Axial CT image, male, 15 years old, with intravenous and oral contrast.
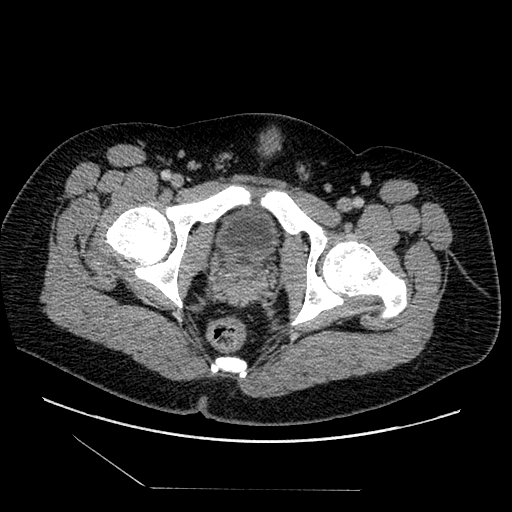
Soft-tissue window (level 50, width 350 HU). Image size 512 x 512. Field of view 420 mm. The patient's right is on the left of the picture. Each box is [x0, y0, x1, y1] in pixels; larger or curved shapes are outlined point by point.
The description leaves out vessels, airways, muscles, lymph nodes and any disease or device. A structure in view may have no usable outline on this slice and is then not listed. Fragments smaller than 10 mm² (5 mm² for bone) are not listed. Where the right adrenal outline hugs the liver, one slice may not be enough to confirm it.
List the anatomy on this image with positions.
The bladder is at outline 246,208 257,209 266,213 273,221 277,234 277,241 273,251 256,259 233,258 224,253 218,247 215,240 222,222 236,210. Rectum: [205, 316, 246, 354]. Prostate gland: [216, 261, 268, 295]. Head of the right femur: outline 138,206 152,208 159,212 166,219 171,230 171,240 167,252 159,260 150,264 139,264 127,260 108,243 106,238 107,231 112,224 125,211. Upper left femur at outline 344,242 365,244 396,277 405,282 406,304 401,312 381,319 386,304 380,295 376,293 342,295 328,286 323,274 325,257 334,246. Remaining bones: outline 230,186 242,187 247,191 249,202 232,206 213,221 196,220 190,226 176,280 181,301 180,307 152,283 138,277 135,269 143,265 164,262 175,249 177,236 173,221 166,215 167,208 207,199; outline 227,357 237,358 245,363 244,377 241,377 238,371 225,370 221,367 219,367 215,372 212,371 211,367 213,364 214,365 216,363 216,360 218,358; outline 272,191 285,193 321,228 326,242 316,260 315,274 343,300 341,304 322,310 315,317 301,323 292,323 304,304 307,279 306,266 312,243 310,235 305,230 293,234 288,232 274,213 262,204 262,199. The body surface (skin) is at outline 249,112 282,114 302,120 353,150 375,146 410,150 442,162 464,178 477,196 487,221 501,299 497,336 483,359 378,409 320,423 263,429 222,423 196,414 167,413 127,401 26,353 18,346 1,290 1,223 37,166 67,139 98,126 122,122 180,126.